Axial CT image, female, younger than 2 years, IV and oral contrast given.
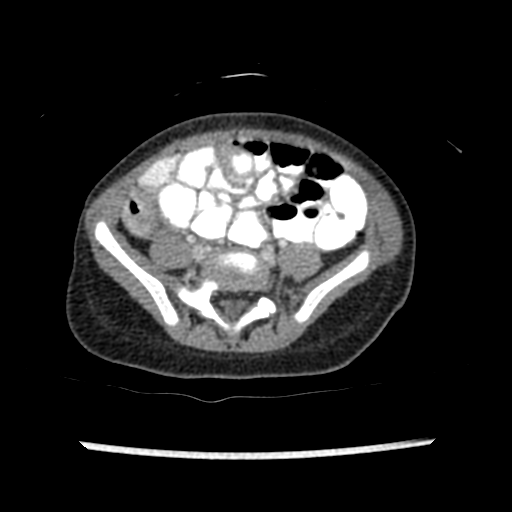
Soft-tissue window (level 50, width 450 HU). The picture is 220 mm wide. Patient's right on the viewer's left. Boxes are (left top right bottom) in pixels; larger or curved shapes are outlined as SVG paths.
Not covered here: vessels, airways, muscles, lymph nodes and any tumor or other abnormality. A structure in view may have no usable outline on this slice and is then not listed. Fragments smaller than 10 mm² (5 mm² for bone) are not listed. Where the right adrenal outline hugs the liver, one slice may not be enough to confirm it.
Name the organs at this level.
Small intestine and large intestine.
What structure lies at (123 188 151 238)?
Large intestine.
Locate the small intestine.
Outline M224 138H283L330 154L361 189L365 204L363 227L345 245L324 251L304 242L274 238H266L259 248H250L230 240L204 239L160 219L137 185V178L158 158Z.
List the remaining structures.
- Bones: outline M100 222H103L106 225L116 242L129 258L145 272L154 277L163 286L169 304L177 319L173 323H167L164 320L157 304L147 288L96 238L95 230L97 224Z; outline M206 281L213 282L216 285V288L210 292L209 302L217 315L227 325L226 327L220 324L215 319L203 315L200 310L184 301L179 295V293L182 290H185L191 294L197 291L202 287Z; (236 297 275 329); outline M364 251L368 254V261L365 268L334 286L316 304L309 316L304 321H298L295 315L300 310L311 291L341 271Z
- Skin surface: outline M220 112H273L326 128L374 160L395 183L407 203L415 228V265L407 296L375 340L338 369L319 375L271 379L166 377L95 355L76 338L70 327L66 290L78 222L92 189L113 166L151 136L185 120Z